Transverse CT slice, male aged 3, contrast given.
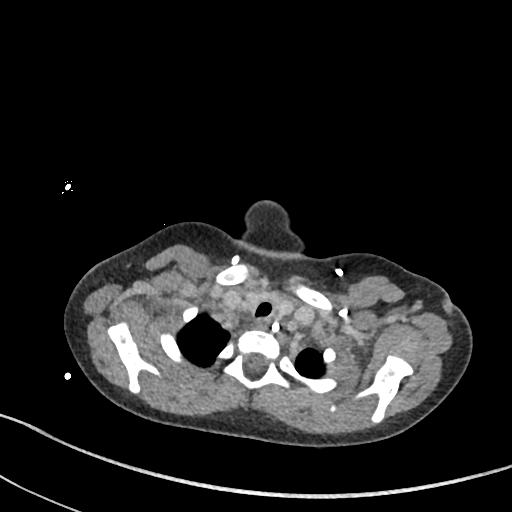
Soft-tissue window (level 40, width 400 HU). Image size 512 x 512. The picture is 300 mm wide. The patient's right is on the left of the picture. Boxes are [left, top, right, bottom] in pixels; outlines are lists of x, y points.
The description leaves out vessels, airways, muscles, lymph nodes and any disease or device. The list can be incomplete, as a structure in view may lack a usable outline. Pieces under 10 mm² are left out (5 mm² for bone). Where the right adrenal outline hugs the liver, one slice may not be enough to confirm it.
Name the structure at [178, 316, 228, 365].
Right lung.
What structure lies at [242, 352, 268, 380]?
Spinal canal.
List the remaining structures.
Left lung: [296, 349, 323, 377]
Esophagus: outline 271,315 277,316 285,324 287,328 287,337 284,340 279,339 269,331 257,329 252,326 252,322 255,319 264,318
Skeleton: outline 118,324 124,324 127,327 140,358 152,366 157,372 154,373 146,369 141,369 137,374 137,383 139,386 139,389 137,391 133,391 130,388 130,379 127,369 120,358 114,342 108,333 108,330 112,326; [161, 335, 179, 360]; [184, 308, 197, 320]; [217, 265, 246, 285]; [220, 345, 233, 357]; outline 238,357 241,358 241,369 246,379 252,382 261,379 269,367 273,365 286,382 286,384 281,385 276,383 267,383 257,387 247,386 234,376 227,373 225,370 226,367; [238, 331, 279, 357]; outline 283,358 287,358 289,360 296,372 302,378 309,380 330,379 334,382 333,387 324,392 315,391 303,380 291,375 280,367 280,362; outline 302,287 320,293 327,299 330,304 330,307 328,309 322,309 303,300 297,293 297,291; [324, 348, 334, 361]; [331, 407, 334, 411]; outline 390,356 400,358 406,362 410,366 411,372 400,380 394,396 384,410 383,416 378,421 375,421 372,417 378,406 379,396 376,393 369,393 365,395 362,395 361,393 372,385 378,371
Outer skin contour: outline 261,202 271,202 285,213 294,233 312,254 367,253 386,258 437,284 462,312 472,336 467,366 452,390 418,422 396,435 356,447 292,447 149,422 109,400 79,369 66,338 64,315 74,288 90,269 157,231 181,222 202,222 231,233 243,231 249,212